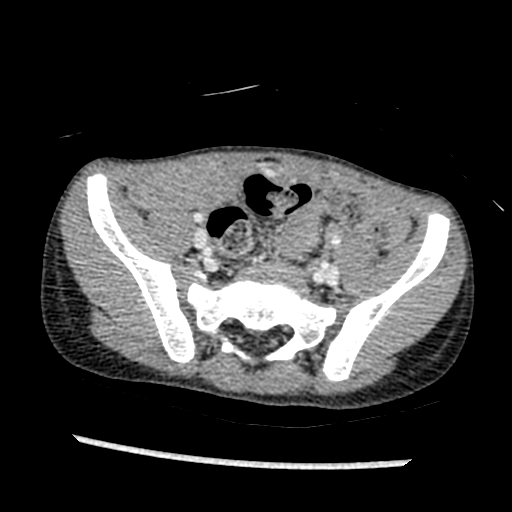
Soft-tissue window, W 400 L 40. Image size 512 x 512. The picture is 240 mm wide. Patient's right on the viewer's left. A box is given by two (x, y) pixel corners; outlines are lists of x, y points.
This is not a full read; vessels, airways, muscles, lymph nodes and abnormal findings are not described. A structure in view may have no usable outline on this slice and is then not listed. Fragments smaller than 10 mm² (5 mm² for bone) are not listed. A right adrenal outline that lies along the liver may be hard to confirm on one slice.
Axial CT, 5 y, boy.
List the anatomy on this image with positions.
| Structure | Location |
|---|---|
| Large intestine | outline (238, 163) (312, 168) (363, 184) (403, 207) (411, 220) (409, 233) (399, 247) (351, 275) (334, 259) (326, 244) (327, 219) (321, 195) (314, 190) (283, 225) (274, 259) (229, 269) (216, 264) (210, 251) (206, 220) (198, 210) (146, 211) (131, 196) (137, 182) (157, 174) |
| Small intestine | (279, 192)-(323, 260) |
| Skeleton | outline (96, 174) (106, 178) (113, 216) (128, 241) (149, 258) (170, 266) (179, 309) (188, 323) (194, 344) (193, 356) (186, 362) (170, 357) (138, 283) (93, 226) (88, 210) (87, 179); outline (246, 280) (260, 284) (281, 284) (293, 290) (301, 299) (324, 308) (333, 308) (335, 318) (325, 327) (323, 337) (316, 344) (298, 350) (289, 359) (266, 358) (294, 336) (294, 329) (287, 323) (254, 329) (236, 317) (229, 316) (219, 323) (214, 332) (201, 329) (197, 324) (197, 310) (188, 301) (189, 287) (196, 283) (216, 291); (222, 341)-(249, 362); outline (433, 213) (441, 214) (449, 220) (445, 249) (437, 265) (388, 308) (388, 312) (364, 340) (348, 376) (336, 381) (329, 379) (323, 371) (324, 363) (330, 344) (340, 332) (346, 316) (359, 303) (389, 289) (407, 271) (421, 248) (428, 216) |
| Outer skin contour | outline (224, 145) (288, 147) (329, 154) (392, 180) (434, 192) (454, 207) (470, 243) (474, 303) (464, 345) (445, 374) (427, 387) (389, 403) (352, 410) (331, 410) (264, 405) (175, 387) (119, 381) (84, 371) (60, 355) (48, 337) (42, 318) (41, 269) (50, 220) (74, 175) (86, 164) (101, 158) (153, 158) |